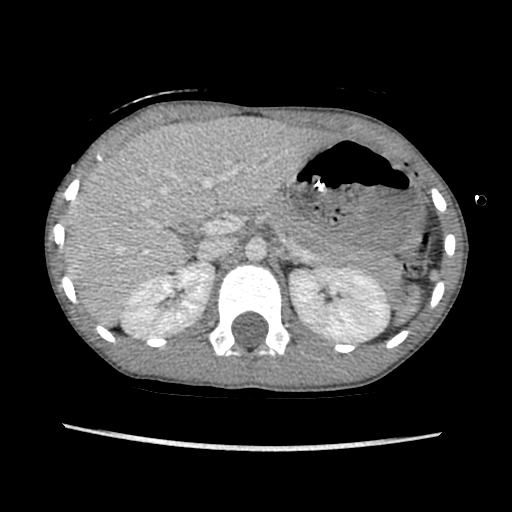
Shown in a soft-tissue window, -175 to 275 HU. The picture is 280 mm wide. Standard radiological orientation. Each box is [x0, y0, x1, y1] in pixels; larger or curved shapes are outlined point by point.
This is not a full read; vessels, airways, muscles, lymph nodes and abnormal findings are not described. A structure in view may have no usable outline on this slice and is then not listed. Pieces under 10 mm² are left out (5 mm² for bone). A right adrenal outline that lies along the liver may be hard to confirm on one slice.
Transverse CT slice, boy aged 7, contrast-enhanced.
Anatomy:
[{"structure": "liver", "location": ["outline 235,116 265,118 334,135 300,159 263,201 246,207 221,209 190,227 183,239 185,259 179,265 159,269 137,282 121,302 115,327 102,324 81,301 66,264 66,226 79,190 116,150 152,128"], "area": "about 80.9 cm² on this slice"},
{"structure": "right kidney", "location": ["outline 198,262 208,263 213,267 214,279 205,307 194,323 175,333 155,338 137,338 123,329 120,323 121,307 136,285 156,274 173,274 183,266"], "area": "about 15.3 cm² on this slice"},
{"structure": "spinal canal", "location": ["[233, 313, 267, 346]"]},
{"structure": "pancreas", "location": ["outline 276,195 285,201 302,222 328,241 348,250 395,259 399,265 400,284 394,302 390,301 382,283 371,273 327,259 292,242 280,232 268,213 262,212 257,215 252,213 256,207"], "area": "about 10.4 cm² on this slice"},
{"structure": "stomach", "location": ["outline 341,138 353,138 382,152 399,164 414,181 420,196 421,216 415,237 405,250 374,252 343,245 312,228 290,204 288,183 297,168 318,149"], "area": "about 34.0 cm² on this slice"},
{"structure": "left kidney", "location": ["outline 323,265 359,270 380,285 387,298 390,315 385,328 377,336 353,343 333,341 316,334 300,319 290,297 290,273 296,268"], "area": "about 18.8 cm² on this slice"},
{"structure": "spleen", "location": ["outline 412,284 416,284 421,288 422,296 420,304 417,310 408,320 400,325 395,326 393,324 394,317 405,297 409,286"], "area": "about 2.0 cm² on this slice"},
{"structure": "large intestine", "location": ["[406, 223, 432, 279]"], "area": "about 3.0 cm² on this slice"},
{"structure": "skeleton", "location": ["[53, 224, 64, 246]", "[61, 277, 76, 302]", "[64, 179, 79, 200]", "[96, 325, 114, 341]", "[147, 338, 165, 347]", "outline 248,265 267,270 279,288 280,319 288,334 288,340 281,354 275,350 273,354 270,353 271,348 265,342 268,322 261,314 252,310 246,310 232,320 230,327 234,342 229,348 231,353 217,354 210,340 210,334 220,322 218,300 224,278 238,266", "[335, 344, 354, 352]", "[387, 331, 407, 348]", "[431, 188, 446, 211]", "[431, 282, 444, 306]", "[444, 234, 455, 255]"]},
{"structure": "outer skin contour", "location": ["outline 174,98 202,98 246,106 342,108 380,120 413,144 451,190 461,210 468,240 461,287 431,337 377,381 354,389 328,392 279,393 142,380 124,375 101,358 73,328 52,289 44,249 48,208 65,174 109,126 140,106"]}]